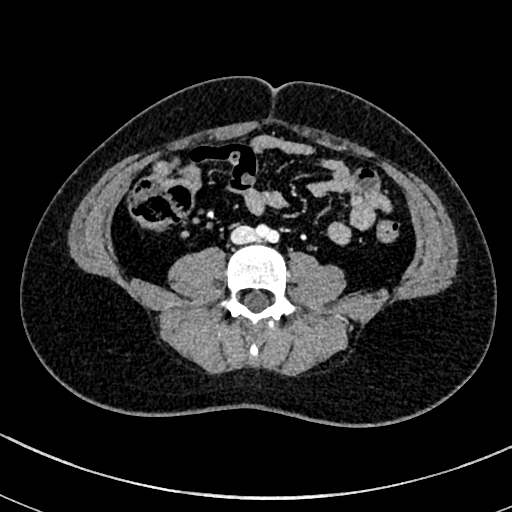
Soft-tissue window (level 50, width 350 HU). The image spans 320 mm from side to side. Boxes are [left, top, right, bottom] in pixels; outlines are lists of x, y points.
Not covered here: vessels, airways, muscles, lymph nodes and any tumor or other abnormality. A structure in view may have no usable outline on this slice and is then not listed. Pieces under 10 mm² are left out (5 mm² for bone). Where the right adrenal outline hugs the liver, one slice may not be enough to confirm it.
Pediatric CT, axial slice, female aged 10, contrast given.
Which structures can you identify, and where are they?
Large intestine: outline 141,178 149,178 168,188 179,184 184,185 194,197 194,206 188,215 159,237 147,234 132,220 126,209 126,195 133,184; [375, 218, 399, 244]
Small intestine: outline 262,134 315,148 311,154 286,153 277,148 256,154 258,167 253,187 258,191 278,191 288,202 286,207 272,208 267,205 260,215 253,214 248,209 244,196 227,187 232,169 228,160 201,162 201,187 195,193 185,183 169,186 148,175 153,169 154,161 170,161 176,155 180,157 180,165 184,166 189,162 188,150 200,144 248,144 251,138; outline 322,159 343,160 351,174 359,166 370,166 375,169 381,181 380,191 391,200 393,210 385,214 379,208 376,208 374,211 375,220 368,229 360,231 353,228 348,222 351,193 348,190 342,192 329,191 321,197 316,197 306,187 310,182 330,180 334,177 331,168 319,165; [326, 220, 351, 245]
Skeleton: outline 256,245 270,248 281,256 286,271 283,297 294,308 287,314 282,313 277,320 268,316 260,318 254,323 241,314 233,316 223,302 228,302 232,298 232,290 227,283 227,269 232,256 243,248 with a hole 245,287 269,289 275,294 276,301 263,311 252,313 234,297 237,290; [250, 345, 257, 355]
Outer skin contour: outline 226,76 249,76 273,84 316,82 351,92 407,127 436,156 463,192 483,232 493,264 497,291 495,323 489,347 477,369 436,407 405,421 375,427 326,425 258,409 230,409 170,417 127,415 98,407 75,395 48,371 34,352 22,322 20,283 32,236 57,191 106,139 134,116 178,90